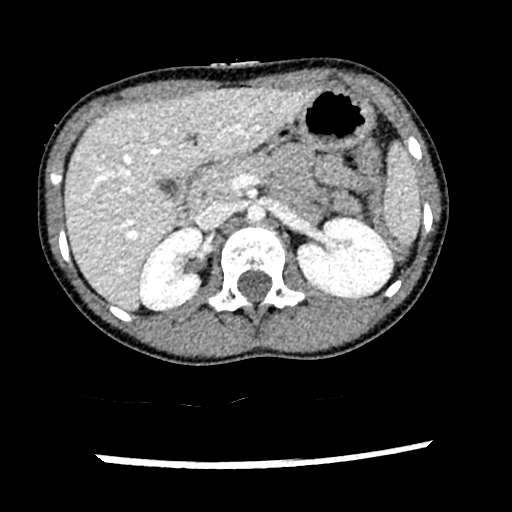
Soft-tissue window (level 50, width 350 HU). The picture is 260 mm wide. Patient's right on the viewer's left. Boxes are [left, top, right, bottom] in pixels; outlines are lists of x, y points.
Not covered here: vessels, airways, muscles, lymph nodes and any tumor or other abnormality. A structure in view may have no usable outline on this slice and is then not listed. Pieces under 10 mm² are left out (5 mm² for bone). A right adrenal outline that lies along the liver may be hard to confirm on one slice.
Pediatric CT, axial slice, female aged 10, with intravenous contrast.
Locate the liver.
Outline 230,88 316,90 297,113 255,147 205,163 183,177 160,180 160,191 175,206 176,223 147,253 141,264 137,284 138,308 127,310 116,305 103,297 84,276 70,243 65,214 65,182 77,143 94,122 118,108.
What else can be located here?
- Right kidney: outline 187,227 196,227 201,232 200,245 188,258 184,267 186,274 198,276 199,287 189,299 176,307 164,311 149,309 143,304 139,294 143,266 150,253 168,235
- Gallbladder: [162, 180, 178, 194]
- Duodenum: outline 188,177 190,179 185,191 184,202 193,222 192,224 187,226 180,226 178,208 172,197 180,192 180,188 177,182
- Pancreas: outline 255,153 262,153 267,158 269,173 264,180 261,180 254,173 243,173 230,177 228,182 235,191 233,198 219,197 200,213 194,213 189,209 186,195 192,180 199,172 211,166
- Spinal canal: [241, 272, 269, 299]
- Small intestine: outline 293,142 317,151 343,155 344,163 359,175 363,184 363,192 353,189 348,192 359,200 362,219 353,214 330,211 318,223 313,224 284,201 266,193 263,184 271,174 270,154
- Stomach: outline 329,86 356,92 373,106 375,124 367,138 353,147 333,151 321,150 295,139 265,142 278,128 297,116 318,90
- Left kidney: outline 337,217 352,218 371,228 384,240 392,256 393,270 390,277 382,287 365,297 344,298 322,291 308,281 301,269 298,260 301,245 316,243 331,251 338,248 338,242 324,233 325,223
- Large intestine: outline 373,138 379,144 383,163 384,187 381,202 383,223 391,236 409,249 408,257 400,263 394,259 386,240 374,226 368,207 364,181 355,167 352,158 352,152 355,149
- Spleen: outline 393,139 400,142 409,158 419,193 419,227 414,240 409,245 401,242 392,234 385,219 384,194 387,177 387,153 388,146
- Bones: [51, 174, 61, 183]; [59, 231, 68, 260]; [110, 306, 130, 320]; outline 244,228 263,228 274,233 284,251 281,271 283,283 289,290 301,292 304,295 302,299 293,305 286,304 282,307 265,302 272,286 272,278 265,271 251,267 243,271 236,282 237,290 247,302 245,305 233,310 218,310 209,302 209,299 217,295 223,287 224,272 221,260 224,246 234,233; [386, 281, 400, 296]; [408, 137, 421, 159]; [423, 204, 432, 230]
- Skin surface: outline 310,57 350,60 383,75 408,100 433,141 447,185 447,226 433,271 414,304 391,327 367,343 345,353 319,359 257,357 212,365 188,365 146,355 101,331 80,312 61,287 46,260 39,236 39,168 46,144 63,115 89,92 149,70